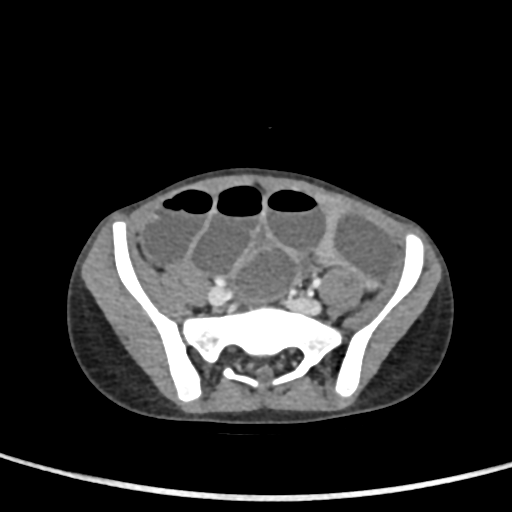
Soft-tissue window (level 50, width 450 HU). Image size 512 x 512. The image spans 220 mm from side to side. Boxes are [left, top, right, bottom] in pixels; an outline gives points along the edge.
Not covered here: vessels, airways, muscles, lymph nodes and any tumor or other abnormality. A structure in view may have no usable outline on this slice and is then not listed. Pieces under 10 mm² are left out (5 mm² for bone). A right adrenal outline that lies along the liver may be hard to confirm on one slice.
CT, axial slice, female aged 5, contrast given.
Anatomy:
Small intestine: outline 239,184 252,184 262,189 292,187 303,190 318,200 325,213 325,231 306,256 301,276 283,297 269,303 248,301 236,293 227,278 209,279 189,263 155,265 145,258 140,249 140,230 150,211 166,197 187,187 202,187 215,192; outline 343,209 378,224 395,239 395,255 384,278 372,277 334,251 332,237 338,217
Large intestine: outline 320,195 325,196 341,205 341,209 336,217 330,238 332,252 341,260 379,282 380,285 373,292 370,293 366,291 361,278 348,267 342,265 320,265 312,258 314,250 326,235 328,228 328,218 326,210 317,197
Skeleton: outline 118,221 125,224 128,255 141,288 156,309 177,326 186,355 199,378 200,394 195,399 184,401 178,397 161,336 151,318 127,289 118,274 113,241 113,224; outline 260,308 302,313 338,332 340,342 303,375 274,384 274,380 294,371 301,363 304,358 301,349 289,346 273,354 251,354 231,343 222,348 214,361 209,362 187,341 183,333 184,322 191,318 221,317; [224, 368, 257, 386]; outline 409,234 416,236 423,246 420,273 411,289 385,315 371,333 362,357 357,387 350,395 342,396 335,388 349,344 358,331 377,317 395,293 404,268 406,237
Outer skin contour: outline 230,169 268,169 327,182 411,220 426,232 439,250 449,275 453,319 444,356 421,388 387,407 346,417 300,424 231,425 149,417 118,405 94,386 76,359 67,327 68,287 86,241 107,216 120,208 174,189 204,174